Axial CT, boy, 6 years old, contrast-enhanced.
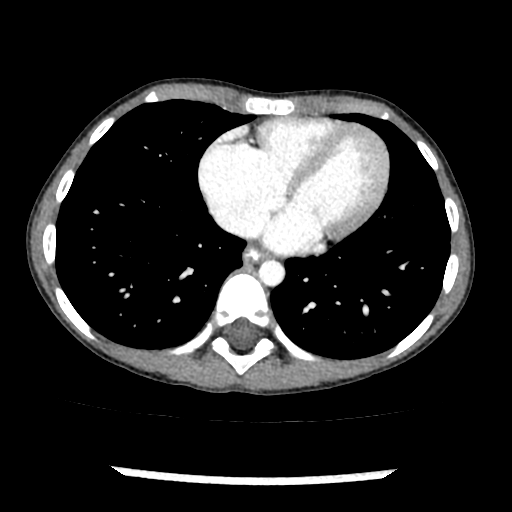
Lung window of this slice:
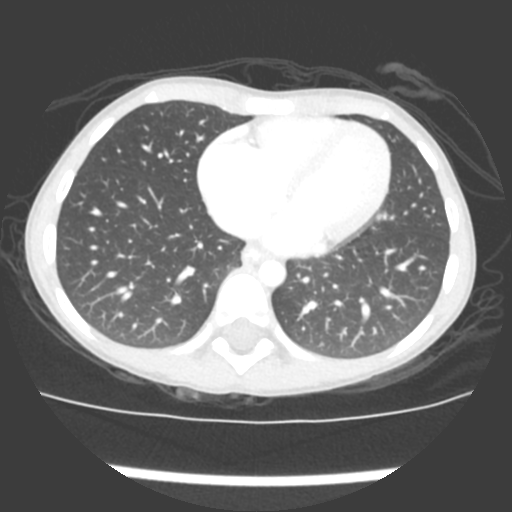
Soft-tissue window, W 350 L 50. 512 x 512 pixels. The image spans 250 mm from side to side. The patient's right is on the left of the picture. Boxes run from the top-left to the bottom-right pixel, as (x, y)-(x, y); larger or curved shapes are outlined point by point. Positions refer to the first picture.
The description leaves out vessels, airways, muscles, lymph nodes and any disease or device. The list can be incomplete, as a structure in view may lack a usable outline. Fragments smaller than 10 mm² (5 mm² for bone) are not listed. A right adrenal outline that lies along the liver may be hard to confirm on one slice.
On this slice:
| Label | Position |
|---|---|
| Spinal canal | outline (239, 320) (245, 320) (250, 322) (256, 329) (256, 340) (252, 346) (246, 349) (239, 349) (235, 347) (230, 342) (228, 337) (228, 330) (230, 326) (234, 322) |
| Right lung | outline (170, 100) (210, 104) (230, 114) (250, 118) (212, 139) (199, 156) (195, 172) (207, 214) (219, 229) (242, 240) (244, 245) (239, 252) (240, 265) (231, 268) (222, 279) (207, 318) (188, 339) (164, 347) (136, 347) (115, 341) (99, 331) (72, 304) (56, 268) (56, 226) (62, 203) (76, 173) (94, 145) (135, 108) with a hole (187, 265) (196, 270) (178, 284) (175, 281) (177, 275) with a hole (130, 281) (134, 289) (123, 301) (115, 291) |
| Heart | outline (290, 116) (326, 117) (365, 126) (383, 142) (388, 157) (387, 187) (374, 212) (331, 247) (308, 255) (276, 253) (221, 226) (211, 214) (198, 180) (200, 161) (220, 136) (251, 122) |
| Esophagus | (244, 245)-(268, 264) |
| Bones | outline (48, 225) (52, 225) (55, 229) (54, 257) (53, 260) (49, 263) (46, 260) (43, 251) (43, 234); (56, 170)-(73, 201); outline (57, 289) (63, 292) (72, 307) (87, 325) (92, 337) (87, 336) (78, 329) (64, 313) (60, 307) (56, 296); (90, 118)-(113, 143); (146, 92)-(157, 101); outline (208, 324) (211, 325) (211, 331) (207, 338) (201, 344) (191, 351) (182, 353) (174, 352) (176, 349) (186, 345) (198, 337) (208, 326); outline (219, 337) (225, 340) (227, 343) (228, 351) (231, 354) (237, 356) (252, 354) (255, 351) (256, 345) (264, 338) (269, 340) (273, 346) (266, 355) (257, 360) (240, 374) (221, 354) (213, 348) (213, 341); outline (237, 274) (248, 274) (259, 282) (265, 296) (267, 307) (266, 313) (268, 321) (265, 325) (254, 323) (247, 317) (241, 315) (230, 322) (221, 325) (218, 323) (216, 315) (220, 293) (228, 279); outline (249, 98) (263, 98) (272, 101) (286, 100) (292, 103) (293, 109) (286, 114) (255, 113) (249, 111) (246, 108) (246, 102); outline (277, 327) (290, 342) (305, 353) (310, 355) (312, 359) (304, 359) (294, 355) (276, 335) (275, 331); outline (429, 315) (432, 317) (431, 322) (421, 336) (403, 351) (393, 356) (389, 356) (399, 343) (408, 336); (418, 141)-(437, 169); (443, 255)-(458, 292); (446, 198)-(458, 231) |
| Skin surface | outline (173, 78) (219, 80) (270, 92) (356, 91) (381, 98) (408, 116) (431, 139) (447, 164) (465, 205) (473, 239) (471, 286) (462, 307) (448, 326) (418, 353) (393, 367) (337, 387) (281, 395) (209, 392) (164, 383) (112, 363) (76, 338) (51, 310) (30, 271) (26, 233) (32, 208) (56, 165) (95, 118) (132, 92) |